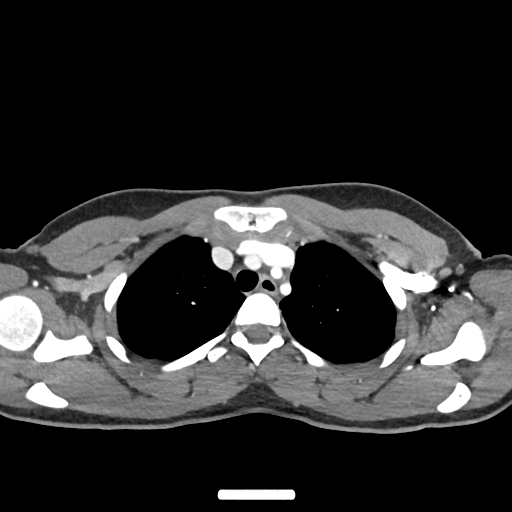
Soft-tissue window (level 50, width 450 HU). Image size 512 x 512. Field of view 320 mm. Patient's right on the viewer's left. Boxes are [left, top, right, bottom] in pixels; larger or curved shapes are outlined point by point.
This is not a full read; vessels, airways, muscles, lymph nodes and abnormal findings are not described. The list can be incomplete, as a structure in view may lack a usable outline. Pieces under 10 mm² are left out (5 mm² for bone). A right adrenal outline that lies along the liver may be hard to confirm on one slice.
Pediatric CT, axial slice, female, 16 years old, contrast given.
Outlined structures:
Right lung: outline 184,236 198,238 209,247 211,262 226,272 237,286 241,304 220,333 185,354 171,359 147,357 131,349 122,338 118,326 118,300 126,283 142,265 161,248; area 41.1 cm²
Vertebral canal: [245, 324, 269, 343]
Esophagus: [254, 273, 279, 296]; area 1.5 cm²
Left lung: outline 317,242 331,244 348,254 381,283 393,305 393,338 384,350 370,359 331,361 302,344 288,328 280,303 292,292 290,276 296,263 296,253 300,248; area 39.1 cm²
Bone: [0, 295, 42, 350]; outline 38,382 43,382 53,394 64,399 67,402 67,405 63,407 52,407 37,403 29,399 26,396 28,390; outline 49,330 55,337 62,340 70,340 77,336 84,335 91,345 91,351 86,354 70,355 49,362 39,362 34,358 33,354; outline 121,273 124,273 126,275 125,282 111,309 108,311 104,304 106,292 110,284; outline 107,336 114,338 123,347 125,356 128,361 123,361 111,350 106,339; outline 222,334 225,335 210,349 213,350 216,348 223,348 225,352 214,361 211,361 206,354 201,359 179,369 169,371 163,369 164,366 187,355; [214, 206, 286, 230]; outline 237,331 240,331 247,341 251,344 267,343 276,334 278,334 281,337 283,343 279,347 275,347 270,350 256,365 249,354 243,348 235,345 232,342 231,337; [235, 293, 280, 325]; outline 293,341 318,356 322,360 323,364 319,366 312,365 307,360 305,354 293,343; outline 401,339 405,341 399,354 392,362 386,366 381,367 386,353 395,343; outline 385,278 393,281 402,287 403,292 406,296 406,303 403,308 399,308 388,293 383,282; outline 466,322 474,323 481,330 483,336 485,351 478,360 474,361 467,358 460,358 449,364 441,365 426,365 421,362 421,359 427,354 440,351 449,346 455,339 459,329; outline 459,382 465,385 470,391 469,398 464,404 453,411 440,411 437,408 438,405 453,392 456,384
Body surface (skin): outline 333,182 362,182 397,190 438,214 481,252 510,254 510,407 476,423 401,433 326,429 266,413 249,413 163,429 81,429 1,416 1,248 17,246 67,210 117,190 265,190